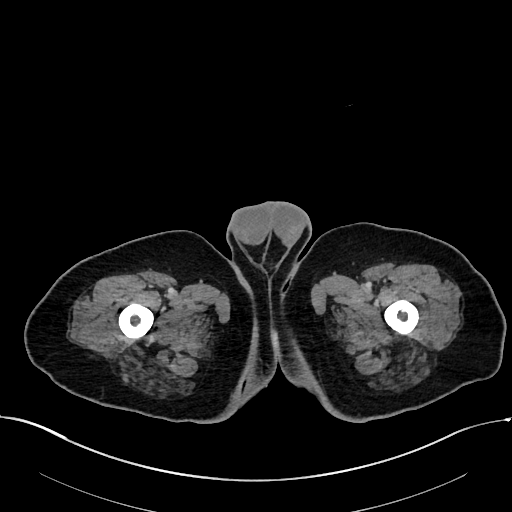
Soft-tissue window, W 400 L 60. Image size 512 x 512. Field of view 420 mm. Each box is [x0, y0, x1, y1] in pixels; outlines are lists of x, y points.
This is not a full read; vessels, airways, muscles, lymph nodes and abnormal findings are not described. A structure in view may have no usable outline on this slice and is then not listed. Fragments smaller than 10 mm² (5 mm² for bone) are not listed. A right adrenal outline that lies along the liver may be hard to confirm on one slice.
Axial CT, boy, 15 years old, contrast given.
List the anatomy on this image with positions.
The gonad (testis) is at [232, 202, 306, 246]. Bones: [118, 303, 153, 338]; [384, 300, 418, 333]. The skin surface is at outline 263,202 287,202 300,208 307,215 315,234 368,222 420,232 456,248 487,281 503,313 505,340 497,370 486,379 469,383 417,409 359,423 333,415 311,391 279,373 249,395 226,419 195,423 169,421 89,401 57,385 32,362 24,342 26,322 34,307 69,268 85,258 131,240 171,230 192,232 217,249 224,250 227,246 226,232 234,213.